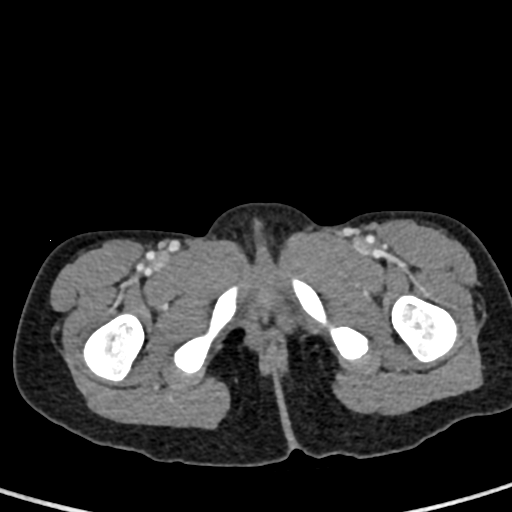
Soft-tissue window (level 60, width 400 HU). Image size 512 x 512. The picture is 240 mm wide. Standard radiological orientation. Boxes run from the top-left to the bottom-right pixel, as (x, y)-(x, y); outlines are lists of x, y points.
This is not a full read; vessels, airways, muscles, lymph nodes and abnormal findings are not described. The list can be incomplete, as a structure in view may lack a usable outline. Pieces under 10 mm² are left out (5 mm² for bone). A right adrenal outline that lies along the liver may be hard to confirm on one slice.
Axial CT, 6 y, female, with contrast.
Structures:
- Right proximal femur: outline (123, 314) (130, 314) (139, 320) (144, 337) (125, 376) (120, 380) (108, 379) (97, 374) (88, 365) (84, 357) (84, 346) (98, 328)
- Left proximal femur: outline (405, 295) (414, 296) (444, 309) (453, 321) (455, 327) (453, 342) (446, 351) (432, 360) (421, 361) (418, 359) (392, 324) (392, 308) (395, 302)
- Other bones: outline (233, 287) (236, 288) (236, 296) (235, 310) (232, 316) (211, 340) (200, 368) (192, 373) (185, 372) (176, 365) (174, 361) (175, 353) (190, 340) (204, 336) (209, 331) (213, 311) (218, 299) (222, 294); outline (295, 279) (308, 285) (315, 292) (321, 303) (325, 315) (325, 323) (318, 321) (303, 308) (294, 290) (293, 281); (331, 326)-(368, 360)
- Skin surface: outline (255, 202) (285, 204) (325, 223) (377, 211) (426, 211) (453, 218) (471, 230) (510, 283) (510, 411) (465, 420) (407, 453) (384, 459) (364, 461) (296, 455) (258, 467) (197, 467) (156, 461) (91, 443) (53, 423) (24, 399) (13, 372) (16, 330) (36, 274) (57, 246) (79, 234) (101, 230) (196, 233) (226, 211)